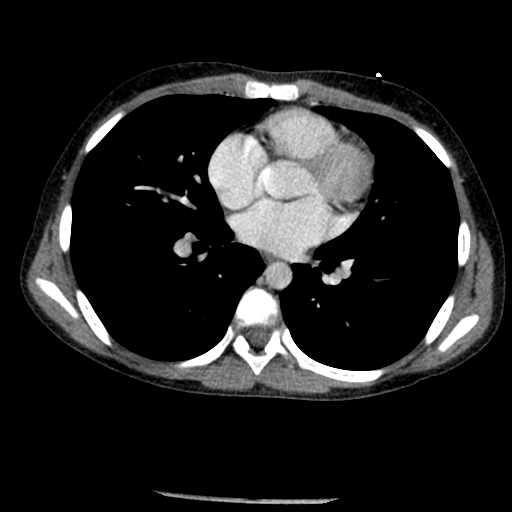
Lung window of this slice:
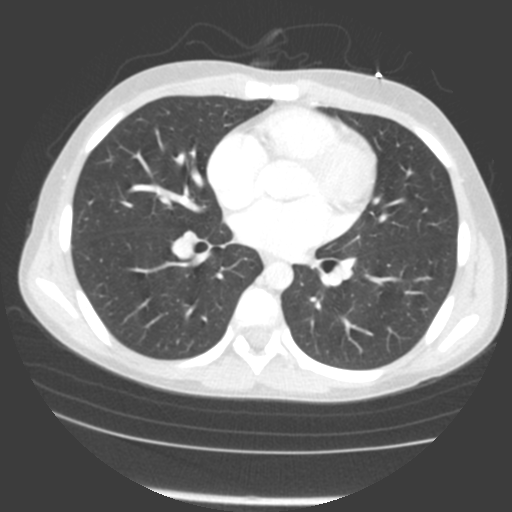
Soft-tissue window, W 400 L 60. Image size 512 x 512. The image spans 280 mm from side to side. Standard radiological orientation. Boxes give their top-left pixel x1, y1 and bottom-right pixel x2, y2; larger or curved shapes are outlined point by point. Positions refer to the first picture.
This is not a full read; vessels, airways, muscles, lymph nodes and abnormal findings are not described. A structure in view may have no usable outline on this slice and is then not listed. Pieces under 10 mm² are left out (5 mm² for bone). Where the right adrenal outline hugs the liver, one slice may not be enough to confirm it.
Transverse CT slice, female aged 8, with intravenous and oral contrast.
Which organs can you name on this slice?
Right lung, heart, spinal canal, esophagus and left lung.
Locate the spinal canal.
At x1=247 y1=328 x2=268 y2=347.
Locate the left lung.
Outline [329, 106, 389, 118, 410, 130, 447, 170, 457, 205, 457, 266, 447, 295, 423, 336, 405, 354, 373, 369, 335, 367, 311, 357, 294, 340, 282, 312, 280, 295, 294, 278, 294, 264, 316, 268, 325, 286, 337, 286, 352, 274, 354, 257, 340, 259, 326, 272, 315, 252, 346, 232, 358, 219, 370, 201, 376, 179, 376, 155, 372, 148, 358, 132, 319, 110] with a hole [371, 277, 392, 277, 393, 279, 378, 284, 373, 282].
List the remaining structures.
Right lung: outline [179, 95, 272, 101, 265, 110, 221, 139, 211, 152, 206, 168, 207, 181, 221, 208, 223, 221, 233, 235, 230, 243, 254, 249, 263, 269, 242, 292, 223, 336, 212, 347, 186, 359, 154, 359, 118, 341, 78, 283, 70, 252, 72, 198, 87, 156, 114, 126, 147, 102] with a hole [195, 171, 202, 178, 200, 186, 191, 177] with a hole [138, 183, 158, 185, 180, 195, 187, 188, 188, 196, 199, 209, 194, 211, 173, 201, 165, 204, 154, 192, 133, 190] with a hole [186, 231, 192, 231, 199, 239, 193, 247, 195, 253, 205, 251, 209, 244, 211, 246, 209, 255, 199, 264, 190, 258, 182, 260, 171, 250, 173, 242]
Heart: outline [288, 105, 322, 114, 357, 135, 371, 153, 373, 180, 364, 205, 343, 232, 305, 255, 284, 258, 248, 245, 234, 233, 210, 182, 208, 167, 215, 149, 229, 134, 269, 110]
Esophagus: x1=261 y1=252 x2=278 y2=263
Skeleton: outline [38, 279, 51, 282, 68, 301, 77, 315, 74, 317, 58, 301, 48, 295, 36, 281]; x1=59 y1=206 x2=71 y2=249; outline [78, 293, 81, 293, 86, 298, 101, 322, 106, 332, 109, 342, 108, 343, 105, 343, 101, 340, 89, 325, 80, 308, 77, 298]; outline [118, 114, 121, 114, 121, 116, 111, 128, 95, 145, 87, 150, 86, 146, 91, 137, 106, 122]; outline [230, 327, 232, 336, 217, 357, 203, 364, 189, 366, 184, 365, 186, 362, 206, 353, 216, 346, 227, 334, 228, 329]; outline [275, 332, 279, 333, 279, 343, 284, 349, 285, 353, 277, 351, 262, 367, 259, 373, 256, 374, 254, 373, 248, 362, 236, 351, 234, 347, 236, 338, 238, 336, 241, 336, 247, 343, 247, 352, 253, 356, 258, 357, 264, 356, 266, 354, 265, 347]; x1=237 y1=288 x2=275 y2=323; x1=246 y1=82 x2=297 y2=99; outline [286, 329, 295, 345, 305, 355, 320, 364, 348, 371, 378, 371, 379, 374, 374, 379, 369, 381, 349, 382, 337, 380, 316, 373, 310, 369, 304, 368, 300, 365, 297, 358, 287, 347, 282, 339, 282, 336]; outline [417, 129, 421, 129, 427, 132, 439, 143, 450, 161, 448, 165, 445, 164, 437, 156, 417, 133]; outline [448, 298, 452, 298, 453, 300, 450, 314, 441, 331, 434, 339, 428, 342, 427, 334, 430, 326, 441, 307]; outline [473, 315, 476, 315, 478, 317, 474, 325, 443, 351, 439, 349, 440, 345, 458, 323, 465, 317]; x1=458 y1=224 x2=470 y2=263
Outer skin contour: outline [200, 61, 274, 71, 336, 70, 372, 76, 412, 90, 444, 116, 463, 143, 485, 187, 505, 253, 503, 312, 495, 333, 481, 350, 444, 373, 370, 397, 339, 401, 232, 397, 167, 389, 123, 375, 77, 352, 39, 320, 22, 292, 20, 267, 42, 190, 62, 151, 93, 108, 121, 83, 160, 66]